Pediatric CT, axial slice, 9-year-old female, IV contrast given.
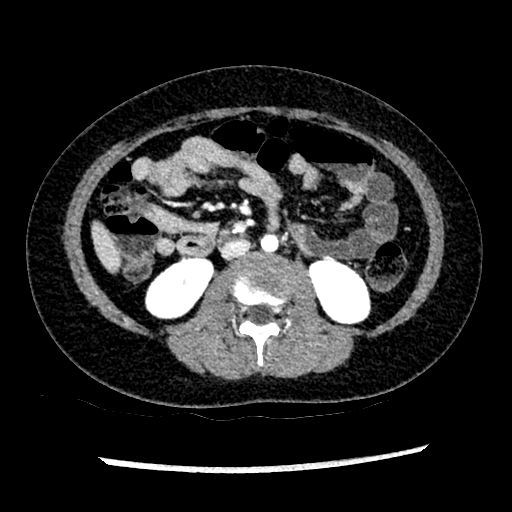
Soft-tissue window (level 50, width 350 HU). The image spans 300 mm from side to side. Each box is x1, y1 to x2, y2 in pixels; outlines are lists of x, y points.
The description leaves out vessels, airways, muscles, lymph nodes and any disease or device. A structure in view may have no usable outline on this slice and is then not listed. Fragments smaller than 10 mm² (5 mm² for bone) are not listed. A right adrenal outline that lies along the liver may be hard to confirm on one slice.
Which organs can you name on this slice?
Vertebral canal, liver, duodenum, small bowel, large bowel, right kidney and left kidney.
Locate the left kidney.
Outline [319, 260, 344, 264, 362, 279, 367, 289, 370, 304, 369, 313, 365, 318, 355, 323, 345, 324, 335, 321, 326, 313, 318, 299, 309, 273, 310, 265].
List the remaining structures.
- Vertebral canal: outline [255, 304, 264, 304, 271, 309, 272, 317, 268, 323, 264, 325, 256, 325, 249, 320, 247, 316, 247, 311, 251, 306]
- Liver: outline [95, 220, 100, 222, 105, 228, 117, 250, 120, 261, 118, 270, 115, 273, 110, 272, 103, 266, 94, 249, 90, 227]
- Duodenum: x1=218 y1=236 x2=235 y2=246
- Small bowel: outline [233, 119, 254, 121, 270, 138, 290, 142, 315, 128, 353, 138, 367, 146, 374, 155, 374, 168, 388, 175, 393, 182, 392, 201, 397, 209, 398, 238, 384, 239, 367, 257, 354, 260, 312, 257, 303, 253, 289, 233, 287, 222, 306, 224, 321, 238, 340, 240, 363, 225, 362, 211, 370, 203, 365, 196, 357, 205, 338, 210, 353, 193, 339, 185, 334, 175, 322, 169, 319, 183, 312, 190, 303, 190, 302, 175, 287, 167, 272, 175, 283, 191, 279, 199, 280, 224, 274, 231, 266, 228, 262, 200, 239, 187, 238, 180, 244, 174, 237, 169, 221, 166, 199, 176, 201, 180, 232, 180, 233, 183, 227, 187, 190, 187, 177, 196, 165, 195, 149, 181, 135, 177, 133, 164, 137, 158, 148, 157, 154, 161, 165, 158, 187, 138, 205, 136]; outline [146, 202, 153, 203, 187, 220, 196, 222, 217, 221, 218, 228, 215, 236, 215, 245, 210, 253, 205, 256, 184, 256, 176, 249, 167, 255, 160, 255, 157, 252, 157, 245, 162, 238, 168, 237, 177, 241, 191, 232, 171, 233, 165, 231, 155, 220, 145, 213, 143, 205]
- Large bowel: outline [124, 161, 130, 163, 133, 175, 129, 187, 141, 184, 148, 189, 149, 195, 141, 210, 160, 229, 160, 237, 152, 257, 152, 271, 146, 279, 138, 283, 131, 282, 124, 275, 120, 253, 106, 226, 100, 200, 109, 170, 118, 162]; outline [273, 117, 280, 118, 289, 123, 298, 124, 304, 128, 304, 131, 293, 139, 289, 139, 286, 137, 270, 136, 266, 130, 266, 127, 268, 122]; outline [390, 240, 397, 243, 402, 249, 407, 260, 407, 268, 400, 280, 392, 288, 381, 292, 373, 289, 369, 285, 365, 274, 366, 265, 374, 250, 382, 242]
- Right kidney: outline [194, 258, 209, 260, 213, 266, 211, 277, 198, 299, 185, 313, 177, 317, 161, 318, 153, 315, 145, 304, 145, 296, 150, 284, 170, 266]
- Bone: outline [241, 278, 243, 278, 246, 281, 245, 284, 250, 290, 253, 289, 259, 290, 261, 292, 262, 291, 270, 296, 282, 300, 282, 302, 277, 305, 272, 305, 267, 302, 253, 304, 246, 304, 241, 302, 234, 294, 234, 287]; outline [246, 321, 249, 321, 257, 326, 263, 326, 273, 322, 279, 328, 277, 335, 270, 335, 263, 344, 263, 363, 261, 365, 259, 365, 257, 362, 257, 349, 253, 338, 250, 335, 241, 334, 239, 332, 240, 325]
- Body surface (skin): outline [246, 64, 281, 66, 321, 74, 382, 100, 432, 140, 454, 167, 471, 197, 479, 221, 482, 246, 479, 286, 471, 311, 450, 346, 421, 374, 393, 391, 341, 403, 254, 403, 212, 409, 167, 407, 130, 397, 89, 376, 60, 349, 41, 320, 28, 280, 26, 232, 38, 189, 56, 159, 94, 121, 141, 92, 194, 72]